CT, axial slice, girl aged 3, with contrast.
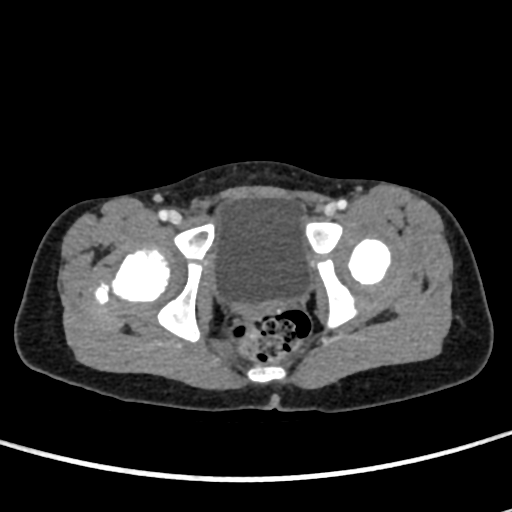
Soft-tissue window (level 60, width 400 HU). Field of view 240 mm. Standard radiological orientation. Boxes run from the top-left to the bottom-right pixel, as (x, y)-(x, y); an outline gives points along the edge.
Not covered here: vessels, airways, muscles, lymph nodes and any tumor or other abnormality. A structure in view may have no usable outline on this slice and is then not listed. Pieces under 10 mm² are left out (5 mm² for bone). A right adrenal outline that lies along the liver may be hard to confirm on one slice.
Structures:
- Right femoral head: outline (139, 248) (155, 248) (167, 258) (170, 265) (170, 278) (164, 293) (158, 299) (150, 302) (132, 302) (109, 293) (108, 301) (100, 305) (93, 295) (96, 285) (102, 281) (109, 283) (125, 255)
- Urinary bladder: outline (238, 196) (294, 198) (304, 204) (307, 214) (304, 233) (312, 271) (311, 286) (304, 296) (290, 301) (238, 305) (217, 295) (213, 275) (218, 232) (216, 210) (221, 202)
- Rectum: outline (289, 307) (302, 308) (310, 315) (313, 325) (307, 342) (290, 359) (282, 363) (256, 364) (246, 358) (231, 338) (238, 322) (247, 315) (262, 314)
- Uterus and cervix: (232, 303)-(277, 314)
- Left femoral head: outline (369, 237) (377, 238) (386, 244) (391, 253) (391, 261) (383, 279) (379, 283) (362, 285) (351, 277) (347, 264) (355, 245) (360, 240)
- Other bones: outline (190, 263) (201, 266) (194, 305) (194, 315) (199, 332) (199, 337) (195, 341) (185, 339) (170, 331) (159, 322) (157, 316) (169, 302) (174, 300) (183, 291) (188, 280) (188, 265); outline (206, 224) (211, 224) (213, 226) (214, 236) (210, 246) (206, 250) (201, 259) (186, 257) (176, 245) (174, 241) (175, 237) (186, 230); (248, 367)-(284, 381); outline (314, 222) (329, 222) (339, 225) (342, 229) (342, 232) (336, 244) (327, 253) (318, 253) (315, 251) (308, 239) (306, 234) (306, 227) (308, 224); outline (328, 259) (331, 260) (333, 264) (334, 273) (338, 281) (348, 290) (353, 298) (353, 306) (356, 311) (356, 313) (351, 318) (334, 327) (330, 327) (328, 325) (330, 313) (329, 299) (326, 287) (317, 266) (319, 262) (324, 262)
- Skin surface: outline (243, 161) (274, 161) (326, 176) (393, 182) (417, 189) (442, 203) (455, 217) (469, 242) (491, 316) (492, 346) (477, 375) (461, 387) (440, 395) (347, 415) (274, 411) (193, 412) (106, 397) (48, 377) (23, 361) (14, 341) (15, 319) (36, 250) (57, 217) (85, 200) (161, 186) (215, 166)